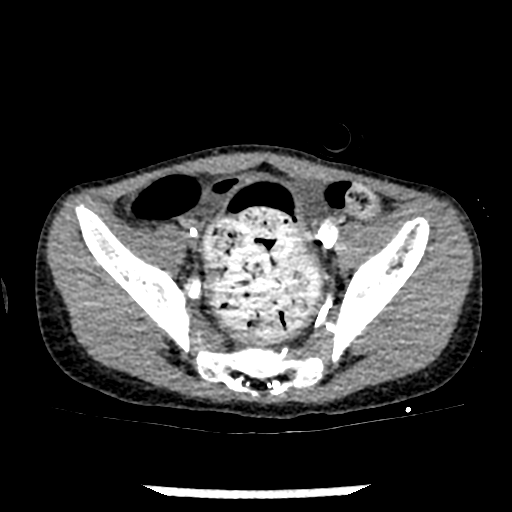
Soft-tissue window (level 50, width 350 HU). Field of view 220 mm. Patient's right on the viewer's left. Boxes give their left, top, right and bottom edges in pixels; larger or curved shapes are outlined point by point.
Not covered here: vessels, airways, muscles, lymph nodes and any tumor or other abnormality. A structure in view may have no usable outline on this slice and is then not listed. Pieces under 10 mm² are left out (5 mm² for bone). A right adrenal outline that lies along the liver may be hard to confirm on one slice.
Pediatric CT, axial slice, boy, 6 years old, contrast-enhanced.
Outlined structures:
| Structure | Location |
|---|---|
| Large intestine | outline (169, 173) (187, 173) (197, 176) (203, 185) (203, 194) (199, 203) (190, 211) (165, 221) (146, 222) (134, 218) (128, 211) (132, 198) (148, 183); outline (260, 175) (277, 178) (291, 189) (299, 207) (299, 225) (295, 224) (281, 211) (270, 208) (251, 208) (237, 218) (220, 216) (220, 212) (228, 196) (246, 181); left=320, top=179, right=380, bottom=219 |
| Rectum | outline (251, 210) (277, 212) (298, 227) (305, 235) (319, 268) (319, 293) (309, 316) (293, 334) (274, 343) (252, 344) (228, 334) (214, 318) (206, 296) (202, 258) (206, 231) (215, 220) (236, 221) |
| Urinary bladder | outline (248, 172) (255, 173) (237, 184) (222, 196) (214, 197) (209, 193) (208, 186) (212, 182) (227, 176) |
| Skeleton | outline (80, 206) (94, 213) (137, 258) (166, 273) (181, 291) (188, 320) (189, 346) (186, 349) (96, 260) (82, 234) (76, 212); outline (252, 348) (266, 350) (285, 360) (304, 361) (317, 358) (322, 364) (321, 375) (309, 385) (296, 386) (292, 382) (297, 372) (292, 367) (273, 375) (259, 377) (227, 366) (224, 369) (226, 374) (243, 388) (243, 390) (238, 391) (221, 381) (206, 379) (198, 369) (197, 357) (201, 352) (233, 354); left=274, top=386, right=286, bottom=393; outline (417, 218) (422, 218) (428, 226) (427, 242) (419, 262) (383, 308) (339, 356) (333, 358) (338, 316) (352, 278) (406, 223) |
| Outer skin contour | outline (235, 144) (291, 148) (323, 160) (345, 162) (417, 182) (444, 192) (463, 209) (479, 245) (483, 294) (475, 341) (467, 358) (450, 379) (428, 393) (375, 409) (293, 419) (257, 419) (128, 403) (82, 384) (61, 369) (42, 337) (34, 294) (38, 242) (56, 201) (70, 189) (86, 182) (156, 166) (200, 150) |